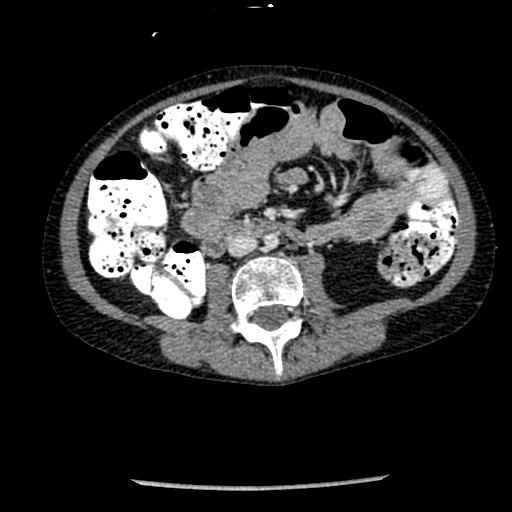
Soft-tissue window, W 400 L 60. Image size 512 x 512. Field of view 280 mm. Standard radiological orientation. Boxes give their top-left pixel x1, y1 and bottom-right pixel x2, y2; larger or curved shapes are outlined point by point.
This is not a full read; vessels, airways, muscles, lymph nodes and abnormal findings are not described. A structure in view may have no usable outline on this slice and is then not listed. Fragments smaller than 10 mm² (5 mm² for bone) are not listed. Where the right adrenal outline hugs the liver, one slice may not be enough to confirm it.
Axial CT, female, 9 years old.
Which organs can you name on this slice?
Duodenum, small bowel and large bowel.
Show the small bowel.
Outline [342, 97, 368, 103, 385, 112, 399, 132, 419, 145, 438, 164, 447, 178, 449, 190, 434, 202, 412, 200, 390, 227, 376, 237, 359, 240, 341, 236, 315, 244, 305, 233, 308, 226, 342, 215, 366, 193, 396, 187, 394, 179, 378, 177, 366, 145, 354, 143, 352, 152, 355, 157, 345, 161, 334, 154, 324, 155, 316, 143, 305, 155, 280, 161, 271, 168, 268, 172, 269, 192, 253, 207, 237, 211, 201, 237, 183, 229, 181, 218, 191, 204, 192, 184, 221, 165, 250, 113, 261, 107, 288, 108, 299, 101, 306, 107, 314, 106, 318, 118, 323, 107]; x1=277 y1=167 x2=309 y2=184.
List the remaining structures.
Duodenum: outline [240, 219, 281, 222, 303, 233, 306, 237, 306, 243, 302, 246, 281, 231, 273, 230, 261, 237, 248, 234, 236, 235, 230, 240, 225, 250, 215, 258, 208, 255, 202, 249, 202, 241, 208, 235, 226, 224]
Large bowel: outline [119, 150, 135, 154, 159, 183, 167, 213, 167, 245, 184, 238, 194, 242, 201, 253, 205, 297, 183, 318, 174, 318, 163, 312, 152, 297, 135, 287, 129, 273, 105, 277, 90, 261, 89, 249, 93, 241, 88, 228, 90, 178, 102, 158]; outline [251, 84, 286, 88, 291, 92, 293, 102, 289, 106, 269, 104, 251, 110, 241, 121, 223, 159, 215, 168, 199, 170, 186, 164, 174, 141, 168, 142, 166, 153, 151, 154, 141, 148, 138, 134, 160, 110, 233, 85]; outline [447, 193, 452, 195, 458, 215, 455, 244, 450, 257, 434, 274, 416, 283, 409, 286, 390, 283, 378, 269, 378, 255, 387, 244, 393, 228, 405, 218, 412, 202, 423, 201, 432, 205]
Bone: outline [264, 259, 283, 259, 289, 262, 299, 273, 303, 288, 303, 295, 296, 305, 259, 305, 245, 317, 248, 323, 267, 331, 276, 330, 288, 321, 301, 320, 298, 334, 282, 346, 280, 373, 276, 372, 272, 353, 265, 344, 250, 342, 232, 328, 233, 324, 239, 323, 232, 299, 231, 286, 234, 274, 247, 262]
Body surface (skin): outline [236, 65, 303, 66, 351, 76, 413, 106, 451, 139, 481, 185, 495, 237, 495, 259, 489, 288, 480, 307, 466, 324, 446, 337, 411, 351, 277, 386, 212, 381, 149, 369, 92, 347, 63, 325, 46, 291, 42, 242, 52, 198, 68, 166, 90, 137, 128, 106, 189, 76]